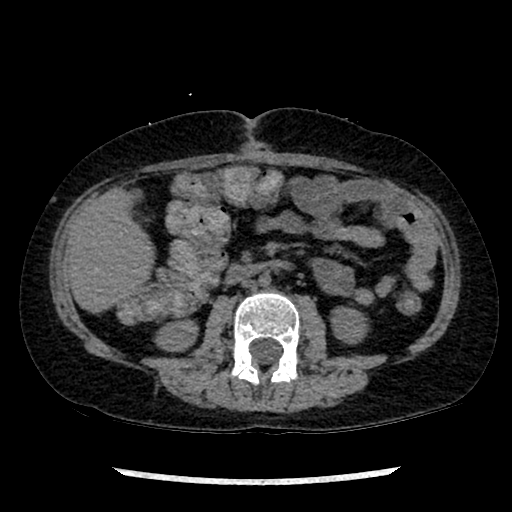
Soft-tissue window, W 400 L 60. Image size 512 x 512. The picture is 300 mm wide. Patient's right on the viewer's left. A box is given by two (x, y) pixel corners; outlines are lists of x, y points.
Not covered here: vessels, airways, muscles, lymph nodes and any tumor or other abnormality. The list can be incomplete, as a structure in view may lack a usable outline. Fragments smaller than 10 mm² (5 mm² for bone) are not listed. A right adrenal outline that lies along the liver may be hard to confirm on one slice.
Pediatric CT, axial slice, male aged 10.
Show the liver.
Outline (112, 188) (124, 190) (131, 204) (129, 219) (150, 239) (154, 259) (146, 281) (136, 291) (103, 311) (89, 312) (79, 305) (72, 293) (67, 252) (82, 216).
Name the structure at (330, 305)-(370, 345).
Left kidney.
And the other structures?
Gallbladder: (131, 210)-(146, 222)
Duodenum: outline (267, 260) (285, 261) (295, 266) (293, 269) (285, 269) (276, 265) (266, 265) (258, 273) (230, 286) (226, 285) (226, 273) (231, 263) (245, 265)
Small intestine: (128, 188)-(144, 205); outline (315, 173) (332, 175) (341, 182) (372, 181) (413, 202) (429, 222) (437, 239) (436, 262) (428, 272) (432, 286) (421, 291) (405, 275) (403, 266) (413, 252) (397, 227) (386, 234) (387, 243) (379, 248) (364, 247) (352, 240) (318, 239) (309, 232) (296, 234) (278, 228) (255, 233) (253, 223) (258, 216) (273, 218) (284, 209) (293, 210) (305, 222) (310, 222) (313, 219) (310, 215) (290, 199) (282, 203) (281, 196) (291, 177) (302, 175) (311, 178); outline (311, 257) (326, 258) (350, 266) (354, 271) (354, 285) (357, 288) (364, 287) (372, 291) (383, 275) (393, 275) (395, 279) (391, 283) (390, 290) (385, 296) (376, 297) (370, 304) (364, 305) (351, 298) (329, 295) (321, 290) (316, 284) (313, 272) (308, 265) (308, 260)
Large intestine: outline (233, 164) (282, 171) (285, 178) (276, 206) (259, 212) (250, 207) (239, 208) (225, 203) (230, 228) (230, 238) (224, 245) (228, 260) (220, 273) (219, 284) (211, 290) (204, 304) (181, 317) (171, 316) (158, 322) (140, 320) (134, 325) (121, 323) (116, 307) (145, 285) (153, 283) (156, 268) (168, 266) (168, 245) (177, 237) (164, 225) (165, 206) (172, 199) (172, 178) (181, 173); (391, 280)-(422, 316)
Right kidney: (152, 319)-(198, 352)
Bones: outline (257, 294) (282, 296) (297, 312) (296, 375) (289, 381) (271, 379) (279, 367) (284, 349) (277, 339) (269, 335) (256, 337) (248, 344) (250, 365) (257, 371) (258, 382) (254, 383) (232, 373) (236, 362) (234, 358) (236, 312) (247, 298)
Skin surface: outline (288, 107) (346, 118) (355, 122) (365, 134) (381, 132) (413, 145) (446, 175) (461, 196) (489, 255) (499, 302) (495, 342) (472, 388) (454, 404) (432, 413) (384, 425) (329, 433) (276, 429) (198, 433) (145, 427) (118, 421) (58, 394) (37, 369) (26, 347) (20, 322) (19, 296) (22, 266) (30, 238) (61, 181) (84, 157) (104, 143) (158, 120) (202, 110) (230, 110) (255, 115)